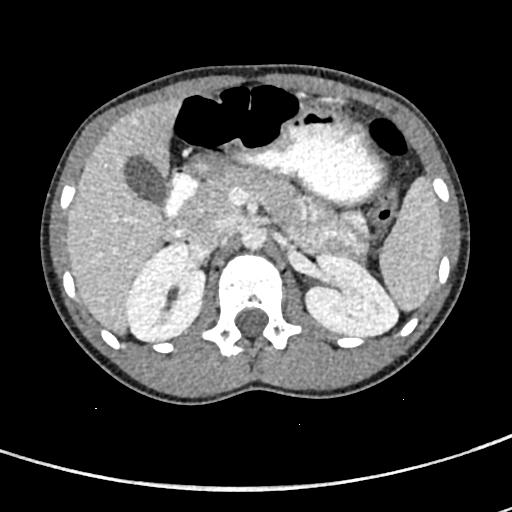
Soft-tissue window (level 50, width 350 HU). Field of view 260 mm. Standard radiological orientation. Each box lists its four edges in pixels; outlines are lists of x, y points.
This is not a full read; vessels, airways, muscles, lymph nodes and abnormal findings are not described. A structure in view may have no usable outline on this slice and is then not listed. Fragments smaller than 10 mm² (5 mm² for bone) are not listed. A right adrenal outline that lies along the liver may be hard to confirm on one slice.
Axial CT, 8 y, boy, with contrast.
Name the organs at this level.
Spinal canal, liver, gallbladder, spleen, stomach, pancreas, duodenum, small intestine, large intestine, right kidney and left kidney.
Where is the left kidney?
Outline (323, 254) (340, 256) (357, 263) (379, 283) (398, 311) (398, 319) (390, 329) (376, 335) (352, 336) (329, 329) (313, 318) (305, 304) (305, 294) (310, 288) (323, 286) (345, 294) (353, 291) (347, 281) (327, 275) (320, 269) (316, 259).
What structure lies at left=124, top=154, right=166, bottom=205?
Gallbladder.
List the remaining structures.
Spinal canal: left=236, top=310, right=265, bottom=336
Liver: outline (169, 100) (179, 101) (179, 104) (169, 134) (167, 174) (144, 152) (130, 153) (122, 165) (123, 181) (130, 192) (142, 203) (155, 206) (161, 212) (160, 245) (141, 265) (127, 290) (123, 303) (126, 328) (125, 335) (122, 335) (105, 327) (80, 296) (69, 259) (68, 216) (82, 170) (109, 128) (135, 110)
Spleen: outline (421, 177) (430, 180) (437, 200) (440, 220) (439, 255) (429, 294) (419, 306) (404, 310) (396, 303) (384, 281) (380, 255) (400, 215) (408, 189)
Stomach: outline (309, 99) (332, 106) (359, 123) (385, 160) (385, 183) (367, 201) (351, 206) (334, 204) (290, 177) (252, 165) (230, 164) (205, 180) (185, 165) (189, 157) (201, 152) (255, 151) (272, 145) (279, 139) (284, 124) (295, 118) (304, 101)
Pancreas: outline (231, 166) (255, 168) (291, 185) (298, 194) (295, 199) (298, 210) (295, 221) (286, 228) (281, 227) (264, 204) (238, 185) (233, 185) (229, 189) (227, 198) (237, 211) (230, 216) (216, 219) (212, 230) (191, 230) (188, 227) (187, 216) (198, 193) (207, 181); outline (328, 240) (336, 240) (344, 244) (356, 254) (357, 259) (352, 259) (342, 254) (324, 251) (322, 248) (323, 244)
Duodenum: left=162, top=168, right=200, bottom=242
Small intestine: outline (307, 195) (312, 195) (333, 206) (361, 211) (369, 235) (369, 244) (365, 255) (359, 255) (350, 246) (334, 238) (325, 239) (321, 243) (320, 253) (308, 253) (285, 232) (300, 217) (297, 199)
Large intestine: outline (249, 84) (284, 88) (299, 101) (297, 113) (282, 123) (275, 140) (263, 147) (235, 147) (218, 151) (197, 149) (177, 138) (174, 124) (186, 96); left=367, top=184, right=398, bottom=243; left=368, top=116, right=409, bottom=157
Right kidney: outline (175, 244) (188, 246) (192, 262) (205, 276) (201, 307) (195, 320) (180, 334) (162, 341) (145, 341) (130, 330) (126, 318) (127, 298) (146, 262) (157, 252)
Bones: left=61, top=186, right=74, bottom=207; left=63, top=272, right=74, bottom=297; left=101, top=330, right=119, bottom=348; left=153, top=343, right=172, bottom=352; outline (238, 256) (263, 258) (277, 270) (281, 280) (282, 318) (286, 323) (301, 329) (290, 335) (282, 348) (274, 347) (263, 334) (269, 317) (261, 308) (253, 305) (245, 306) (234, 317) (240, 337) (233, 344) (241, 349) (236, 354) (224, 355) (214, 341) (203, 337) (204, 332) (218, 323) (221, 310) (220, 277) (229, 262); left=338, top=337, right=362, bottom=347; left=401, top=318, right=417, bottom=335; left=433, top=179, right=448, bottom=201; left=439, top=257, right=449, bottom=282
Skin surface: outline (255, 64) (304, 64) (340, 70) (397, 92) (421, 111) (441, 138) (463, 190) (469, 218) (469, 259) (465, 279) (450, 313) (424, 348) (400, 370) (361, 391) (330, 398) (253, 391) (194, 405) (154, 399) (131, 389) (103, 370) (75, 341) (58, 315) (46, 286) (40, 252) (40, 228) (48, 188) (56, 166) (78, 127) (112, 98) (181, 70)